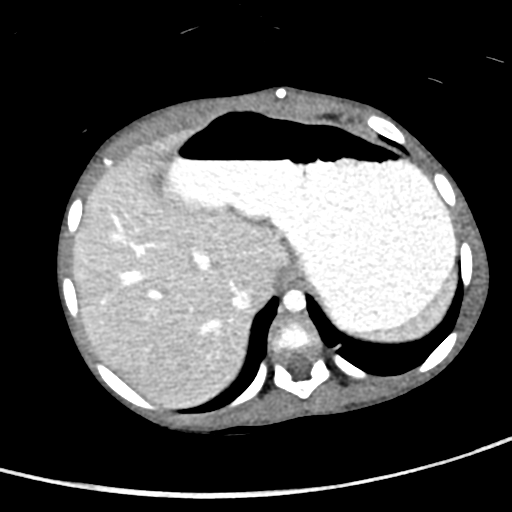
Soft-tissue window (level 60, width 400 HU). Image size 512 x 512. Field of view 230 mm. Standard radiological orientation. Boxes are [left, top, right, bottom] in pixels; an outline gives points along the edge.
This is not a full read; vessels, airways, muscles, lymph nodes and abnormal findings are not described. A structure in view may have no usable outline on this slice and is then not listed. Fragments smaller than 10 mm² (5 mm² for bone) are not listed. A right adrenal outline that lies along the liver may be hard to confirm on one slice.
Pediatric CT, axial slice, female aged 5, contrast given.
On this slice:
The liver is at outline 189,128 190,131 164,155 163,166 152,181 155,192 179,210 206,215 228,212 247,222 267,227 285,248 289,261 276,270 268,299 251,318 245,354 233,378 211,397 195,405 171,408 154,403 138,392 108,367 92,348 80,314 73,246 86,202 101,177 144,144. The stomach is at outline 232,109 254,109 275,116 338,124 388,146 424,173 449,211 456,251 449,272 423,309 406,321 385,329 344,331 329,318 316,292 305,280 292,246 271,222 249,218 233,208 217,212 193,211 176,206 165,198 164,177 179,144 216,114. Right and left lungs: outline 272,298 277,299 277,309 267,331 265,355 251,382 234,399 225,405 209,411 195,411 193,409 219,395 237,378 244,365 248,352 254,318; outline 457,290 461,292 461,302 451,331 420,364 395,375 368,373 337,353 337,346 327,346 320,337 306,306 306,299 310,296 339,331 354,339 371,343 399,344 418,340 431,332 446,315. The esophagus is at [284, 265, 302, 280]. Spinal canal: [288, 354, 310, 375]. Spleen at outline 454,267 456,269 456,280 447,309 442,318 426,333 413,339 398,342 374,341 354,335 390,330 413,319 433,300. Bones at [64, 280, 77, 314]; [68, 201, 81, 230]; outline 100,366 104,366 117,376 142,398 148,404 148,406 143,407 132,403 112,389 102,378 98,369; outline 261,367 265,369 265,376 257,392 249,399 240,403 236,403 235,401 237,398 252,383; outline 318,361 323,363 328,372 328,375 306,397 296,395 280,387 275,382 274,375 276,368 278,366 283,368 294,381 299,382 308,380 311,377 312,369; [277, 324, 309, 347]; [336, 357, 363, 377]; [368, 116, 403, 141]; [422, 335, 455, 370]; [434, 174, 455, 204]; [460, 244, 471, 282]. Skin surface: outline 273,87 310,90 369,105 398,123 437,159 463,194 481,235 488,265 485,300 466,340 442,369 419,386 374,407 342,415 308,416 207,433 162,427 144,419 111,395 88,368 74,342 57,284 57,246 64,211 74,186 97,149 133,120 187,100 239,96.